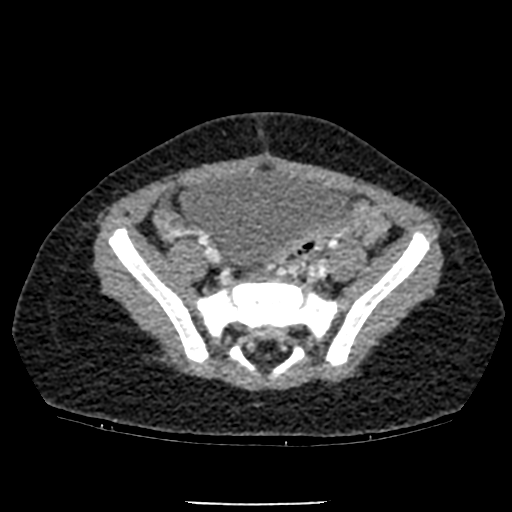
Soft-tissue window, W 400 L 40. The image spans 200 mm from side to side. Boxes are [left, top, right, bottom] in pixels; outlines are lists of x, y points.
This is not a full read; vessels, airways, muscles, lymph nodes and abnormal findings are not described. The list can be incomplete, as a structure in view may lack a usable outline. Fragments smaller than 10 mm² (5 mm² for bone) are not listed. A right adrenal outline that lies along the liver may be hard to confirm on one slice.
Axial CT, female under 2 years old, IV contrast given.
On this slice:
[{"structure": "large intestine", "location": ["outline 360,197 368,198 378,205 393,223 392,230 380,241 365,248 346,237 332,237 315,258 296,271 282,267 272,260 274,254 298,238 337,220"]},
{"structure": "urinary bladder", "location": ["outline 254,170 271,170 311,182 346,195 349,202 330,221 299,235 257,261 246,266 233,265 199,224 183,216 178,196 197,184"]},
{"structure": "bones", "location": ["outline 120,229 127,233 135,250 161,287 187,310 191,322 205,346 207,354 203,360 195,361 187,355 180,336 169,316 113,250 110,239", "outline 242,284 290,284 296,286 305,297 313,294 333,302 336,311 327,329 320,336 303,323 249,326 240,321 227,323 214,335 204,321 200,304 213,296 230,295", "[231, 347, 250, 367]", "[275, 348, 303, 373]", "outline 418,233 428,243 428,248 422,258 411,272 376,304 357,332 346,359 340,364 331,363 327,358 328,351 354,303 386,274"]},
{"structure": "skin surface", "location": ["outline 251,111 303,113 343,126 435,188 463,218 495,284 502,316 485,367 469,395 456,409 417,426 362,436 207,437 140,429 77,415 55,406 39,390 16,342 14,315 34,258 53,227 98,182 140,154 206,120"]}]